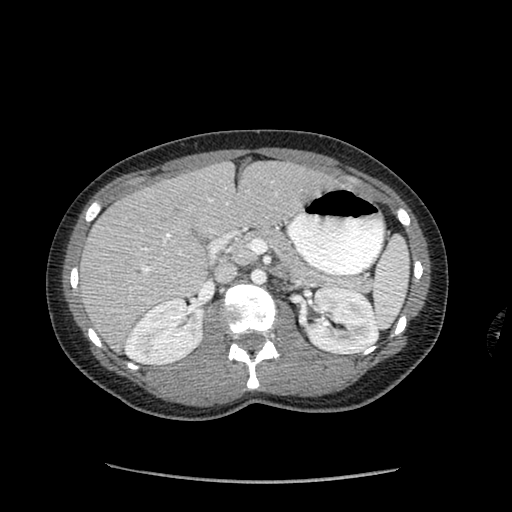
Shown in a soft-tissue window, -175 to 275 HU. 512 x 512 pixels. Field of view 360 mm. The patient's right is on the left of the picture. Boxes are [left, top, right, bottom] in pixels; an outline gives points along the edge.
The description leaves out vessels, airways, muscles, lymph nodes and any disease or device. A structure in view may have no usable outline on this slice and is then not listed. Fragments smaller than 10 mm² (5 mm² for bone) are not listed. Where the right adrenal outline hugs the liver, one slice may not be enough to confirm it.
Transverse CT slice, 16-year-old girl, with intravenous and oral contrast.
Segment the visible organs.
Liver: outline 264,160 300,164 339,183 319,191 278,223 250,222 212,237 202,237 199,240 207,256 208,271 199,289 191,296 169,297 150,306 128,331 121,351 114,352 88,317 79,287 82,251 96,220 122,198 176,176 230,161 234,165 234,182 237,183 248,164
Right kidney: outline 173,299 182,299 189,314 202,311 203,329 198,346 183,357 166,364 143,364 131,360 124,348 137,322 153,308
Duodenum: outline 245,226 248,228 247,231 236,236 231,241 217,264 212,268 210,265 208,251 209,242 219,236; outline 276,262 279,262 281,264 286,273 286,276 283,279 271,275 265,269 267,267 273,266
Pancreas: outline 261,226 272,226 281,230 299,259 308,267 335,278 367,275 372,279 371,288 368,291 363,291 341,285 313,286 298,281 289,274 271,245 260,236 251,237 247,243 248,247 257,254 255,259 246,266 236,265 231,258 232,248 242,236
Spinal canal: [237, 332, 264, 350]
Stomach: outline 335,188 349,189 373,202 385,223 385,239 375,262 354,275 334,275 312,267 302,258 285,231 288,222 308,202
Left kidney: outline 324,287 343,288 357,292 367,299 378,331 378,338 373,344 361,351 343,354 326,351 312,343 305,327 325,315 314,303 316,292
Spleen: outline 395,233 399,233 407,244 409,276 401,308 391,325 383,330 378,324 374,308 373,283 378,262
Skeleton: [70, 268, 77, 287]; [86, 203, 99, 220]; [88, 329, 100, 345]; [225, 285, 274, 334]; outline 267,342 270,342 274,346 277,355 275,357 264,359 256,363 255,374 258,381 258,385 254,388 250,388 247,385 250,374 249,366 242,361 230,358 230,348 232,345 235,344 244,350 251,360 254,360 265,343; [364, 346, 374, 353]; [395, 317, 405, 333]; [398, 209, 409, 224]; [414, 262, 422, 277]
Outer skin contour: outline 224,130 299,130 346,142 396,174 431,214 441,235 447,260 447,301 443,322 427,354 395,386 373,401 353,409 326,413 254,403 213,419 169,419 144,413 113,396 80,371 62,349 48,311 46,269 52,241 70,205 93,180 125,158 180,138